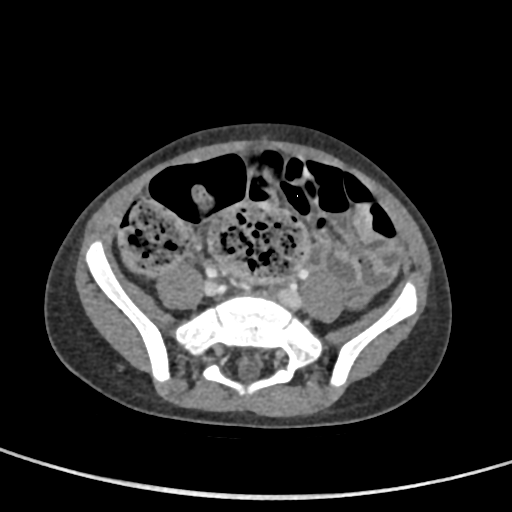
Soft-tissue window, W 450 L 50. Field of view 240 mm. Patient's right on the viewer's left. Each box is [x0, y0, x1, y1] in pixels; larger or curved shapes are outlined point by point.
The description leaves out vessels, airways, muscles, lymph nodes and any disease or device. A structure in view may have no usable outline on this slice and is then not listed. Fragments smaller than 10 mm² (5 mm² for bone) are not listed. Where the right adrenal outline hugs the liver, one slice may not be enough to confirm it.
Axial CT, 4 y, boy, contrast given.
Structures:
Small bowel: outline 262,148 346,168 364,182 389,212 401,239 399,270 393,280 363,308 350,309 341,286 325,271 309,267 307,263 315,241 311,221 283,203 248,199 249,177 261,174 266,167 260,154. Large bowel at outline 250,149 258,151 264,167 253,173 245,165 247,187 241,201 282,208 296,216 309,235 307,257 289,278 276,284 259,283 244,279 219,265 206,247 204,233 207,221 189,226 191,247 186,257 173,267 156,275 142,276 123,264 117,241 120,220 126,208 144,193 147,183 159,170 170,164 226,152 241,155. The bone is at outline 95,242 101,243 110,269 123,291 160,333 167,357 169,374 167,379 160,381 154,376 150,357 139,330 95,280 86,260 86,254 90,246; outline 245,296 263,298 281,306 321,346 317,357 296,368 288,381 261,387 250,393 248,388 253,383 266,380 287,368 289,356 283,348 228,345 219,341 199,353 193,353 176,337 179,327 207,310; outline 212,365 217,366 220,373 225,378 239,384 244,392 240,393 234,387 218,381 207,379 203,373 208,367; outline 408,282 415,289 415,311 386,328 370,340 354,359 345,381 338,386 334,385 331,382 331,379 342,347 380,319 394,304. Body surface (skin) at outline 244,123 303,126 345,143 376,165 402,190 432,232 449,285 449,337 443,357 431,378 398,407 356,423 301,429 250,429 173,421 139,413 105,397 72,373 52,347 44,316 46,283 62,242 83,210 127,170 164,146 194,132.